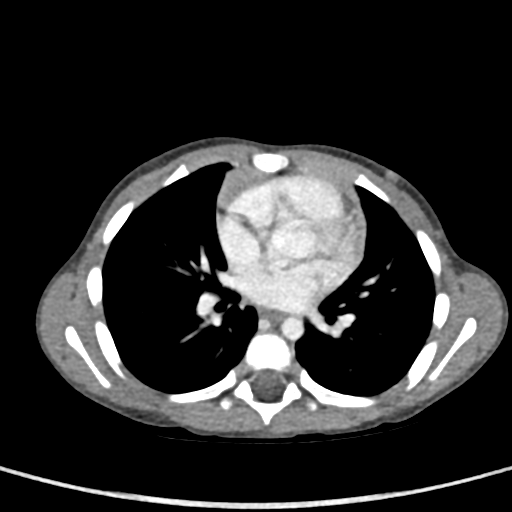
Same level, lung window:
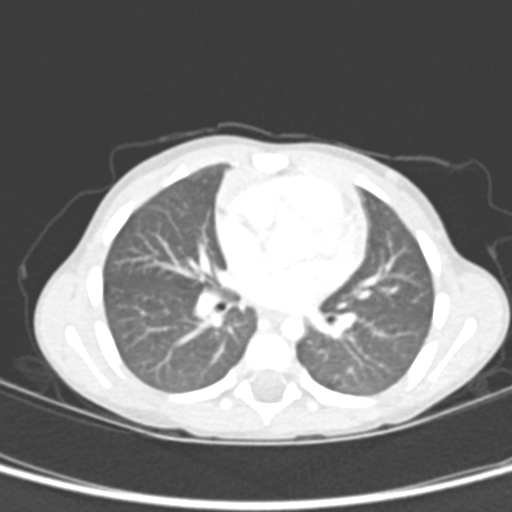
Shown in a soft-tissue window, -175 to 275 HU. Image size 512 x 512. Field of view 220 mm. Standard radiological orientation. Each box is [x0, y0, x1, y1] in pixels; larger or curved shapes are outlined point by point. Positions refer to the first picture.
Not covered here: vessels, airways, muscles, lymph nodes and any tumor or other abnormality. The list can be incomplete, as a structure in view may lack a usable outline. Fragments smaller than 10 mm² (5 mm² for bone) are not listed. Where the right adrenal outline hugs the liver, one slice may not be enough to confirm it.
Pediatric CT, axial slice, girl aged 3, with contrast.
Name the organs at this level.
Vertebral canal, right lung, left lung, heart, thymus, esophagus and left nipple area.
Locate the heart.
Outline 296,174 316,177 335,187 357,215 361,230 359,263 312,308 299,313 257,305 244,299 230,281 228,263 218,234 222,214 237,194 260,182.
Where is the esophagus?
At [259, 309, 286, 327].
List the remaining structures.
- Vertebral canal: outline 261,369 273,369 280,372 283,375 285,379 285,389 281,396 277,399 263,400 257,398 252,393 252,376 256,371
- Right lung: outline 217,164 226,166 213,207 215,237 225,261 224,267 210,260 205,234 197,244 197,261 189,257 186,265 180,263 168,244 158,236 172,263 156,259 153,263 187,278 207,281 212,286 204,287 197,296 193,306 193,315 197,319 195,326 180,337 175,346 188,342 208,328 215,329 213,333 216,336 221,328 233,335 234,327 240,324 235,321 226,325 225,320 235,309 254,312 255,330 239,360 220,379 188,391 165,391 149,385 134,373 116,346 104,306 104,265 116,235 134,212 175,182 with a hole 222,341 224,351 211,364 211,358; [222, 290, 235, 299]
- Left lung: outline 361,190 386,204 415,239 431,275 433,308 427,334 405,372 376,393 356,395 319,383 298,360 296,345 310,328 332,340 356,343 350,329 355,322 363,320 354,311 327,313 321,306 350,279 366,256 369,224 with a hole 393,255 396,258 388,275 373,287 367,298 358,300 352,290
- Thymus: outline 242,165 253,166 264,172 267,172 268,175 265,178 256,181 236,192 230,198 224,208 219,208 217,206 218,196 226,175 230,171; outline 296,166 324,170 341,177 353,187 357,194 359,203 356,203 340,187 325,177 303,172 293,172 292,169
- Left nipple area: [385, 170, 400, 181]
- Bone: outline 70,328 75,331 87,354 88,359 93,364 98,373 105,379 107,385 104,385 99,380 94,372 88,367 87,361 68,342 66,337 66,331; [87, 269, 101, 302]; outline 98,324 102,324 107,329 113,341 119,359 118,367 120,369 119,370 121,372 121,375 118,374 112,367 102,352 96,335 96,327; [104, 205, 131, 240]; [166, 166, 186, 183]; outline 229,374 233,374 238,383 246,383 249,386 253,398 257,402 266,404 279,402 290,385 298,386 299,394 295,399 281,408 268,420 263,419 248,402 239,397 233,387 229,387 212,397 196,401 178,402 174,399 175,396 179,394 194,392 212,386; outline 264,334 276,336 281,339 286,345 289,352 289,361 284,367 278,369 269,367 256,368 249,364 247,361 246,355 251,342 256,337; [255, 154, 285, 171]; outline 304,373 317,384 327,390 339,394 364,398 368,400 369,403 362,407 343,407 324,403 320,401 310,391 300,385 300,377; outline 362,176 377,187 387,199 382,199 369,189 362,186 358,182 358,179; outline 429,344 433,344 435,346 435,352 429,370 415,384 412,385 408,377 410,369 421,351; [418, 233, 439, 271]; outline 468,320 472,320 475,323 475,329 473,333 454,350 435,378 431,379 429,375 430,373 443,361 453,347 462,328; [434, 295, 449, 325]
- Body surface (skin): outline 206,138 243,138 275,145 333,146 392,170 427,201 454,248 490,276 510,300 510,329 474,374 432,405 401,421 353,433 285,439 210,437 135,421 83,395 54,368 40,344 36,314 42,295 79,244 106,197 127,174 160,154